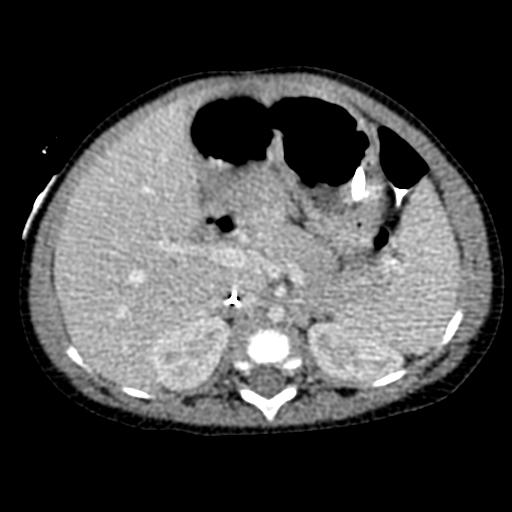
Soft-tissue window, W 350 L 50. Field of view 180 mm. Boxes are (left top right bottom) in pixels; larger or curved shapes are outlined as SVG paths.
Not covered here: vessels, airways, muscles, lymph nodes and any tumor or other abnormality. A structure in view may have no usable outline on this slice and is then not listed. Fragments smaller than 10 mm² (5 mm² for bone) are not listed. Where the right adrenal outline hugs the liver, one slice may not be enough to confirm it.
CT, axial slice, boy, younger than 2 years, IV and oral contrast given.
On this slice:
| Label | Position |
|---|---|
| Liver | outline M244 82L293 84L338 96L291 88L272 92L226 89L196 101L183 120L187 149L201 167L219 175L270 168L279 176L300 213L296 218L274 221L267 228L264 264L267 296L250 307L218 306L211 313L192 317L159 332L149 344L147 364L161 387L143 389L109 379L95 370L79 352L58 306L54 260L72 194L95 160L114 141L154 112L195 92Z |
| Right kidney | outline M206 317L220 318L230 328L227 343L217 365L207 379L195 387L184 390L166 387L152 368L150 350L153 343L163 332L171 328Z |
| Stomach | outline M233 91L258 95L284 92L320 95L348 105L362 118L377 159L381 208L373 232L361 248L348 253L337 252L325 231L306 214L284 178L271 165L220 172L198 161L188 142V116L203 100Z |
| Duodenum | (201 200 241 239) |
| Vertebral canal | (250 365 284 395) |
| Pancreas | outline M275 224L292 225L308 233L336 257L341 270L373 268V278L360 288L338 298L325 311L309 308L304 302L308 285L302 268L291 257L277 253L269 246V232Z |
| Left kidney | outline M318 322H330L374 336L395 348L402 355L403 363L397 370L368 381L333 377L319 367L309 346L308 330L311 325Z |
| Spleen | outline M425 180H429L435 189L453 233L459 275L455 303L441 336L427 351L413 352L338 321L333 309L337 302L373 282L395 259L402 214L414 190Z |
| Small bowel | outline M382 221H384L389 226L392 235V248L389 257L378 266L361 264L353 267L343 268L341 265V257L356 253L364 248L370 241Z |
| Large bowel | outline M378 123L389 126L405 138L420 152L430 167L429 173L401 197L398 207L395 206V193L384 177L381 168L375 134V126Z |
| Bone | (69 350 80 361); (126 389 145 396); (236 362 249 369); (241 387 295 419); (248 330 288 362); (284 360 299 368); (374 370 404 385); (442 311 461 343) |
| Body surface (skin) | outline M288 65L335 70L384 92L413 113L477 185L495 224L505 278L501 318L487 352L457 389L432 405L376 421L315 431L205 436L181 431L145 430L105 419L71 401L50 382L32 355L22 329L18 303L24 231L50 182L91 130L116 109L158 84L195 72Z |